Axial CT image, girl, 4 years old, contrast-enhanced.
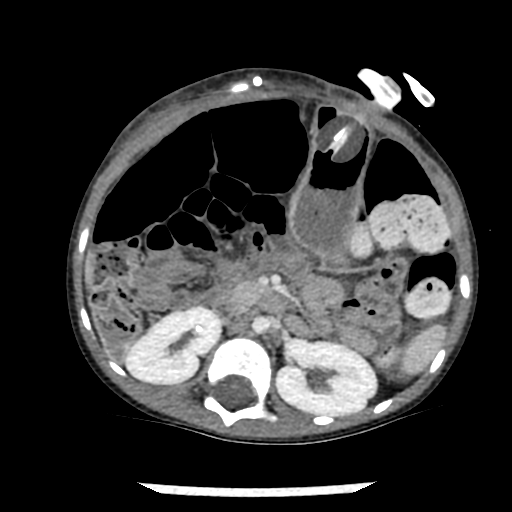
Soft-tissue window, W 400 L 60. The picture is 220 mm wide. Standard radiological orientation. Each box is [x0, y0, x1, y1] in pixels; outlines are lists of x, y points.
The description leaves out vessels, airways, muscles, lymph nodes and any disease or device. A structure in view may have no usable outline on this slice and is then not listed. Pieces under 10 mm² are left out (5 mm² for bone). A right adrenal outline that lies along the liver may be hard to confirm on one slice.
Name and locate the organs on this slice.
- Spinal canal: [214, 375, 256, 411]
- Liver: [85, 250, 92, 284]
- Spleen: outline 434,325 443,326 445,331 444,340 440,349 420,371 410,375 403,374 400,371 400,363 406,347 418,334
- Stomach: outline 323,103 359,116 371,130 370,148 358,189 344,262 311,250 295,237 290,227 290,211 310,161 316,110
- Pancreas: [230, 280, 265, 305]
- Duodenum: [212, 295, 238, 324]; [257, 289, 288, 312]
- Small intestine: outline 215,172 237,180 255,194 287,198 289,230 316,257 312,269 320,275 356,276 372,270 378,257 405,255 407,265 400,297 403,313 401,337 386,341 366,358 342,342 295,334 282,320 289,304 294,303 303,316 308,318 309,315 301,298 279,272 266,272 240,280 228,293 215,297 208,307 195,304 168,311 142,309 134,293 132,277 145,258 145,234 174,214 184,199 204,187
- Large intestine: outline 269,96 293,97 305,113 309,154 298,186 288,196 258,193 239,179 212,171 206,183 187,194 173,213 151,226 143,235 143,259 131,274 131,288 144,319 144,330 128,348 123,363 115,363 104,348 87,302 94,263 90,235 102,199 135,158 191,115 219,104; outline 380,134 398,140 417,155 447,211 456,257 456,289 449,311 432,320 413,324 406,317 402,295 409,257 405,253 393,252 357,260 348,252 368,159; [371, 341, 406, 375]
- Right kidney: outline 194,306 211,310 221,323 218,340 205,356 197,356 199,364 195,373 179,383 159,385 133,376 125,365 125,357 132,346 166,315 177,310 186,311
- Left kidney: outline 292,338 334,342 361,355 373,369 377,380 376,392 367,399 365,407 349,415 329,416 308,413 288,404 276,389 275,377 278,370 287,364 283,344
- Skeleton: [79, 229, 88, 251]; [81, 309, 90, 329]; [110, 362, 124, 375]; outline 237,338 255,342 263,349 269,359 269,387 262,401 262,409 266,416 240,418 227,426 218,413 204,405 208,397 213,398 231,413 255,406 259,402 258,394 251,380 244,375 229,373 214,382 211,382 208,377 208,369 217,349 222,344; [314, 416, 332, 424]; [374, 400, 391, 413]; [430, 350, 444, 372]; [460, 275, 469, 297]
- Outer skin contour: outline 243,68 276,68 316,76 342,84 383,110 409,119 443,160 463,196 477,253 477,294 468,332 453,363 431,393 409,412 380,427 338,439 293,445 240,443 209,437 158,421 128,404 99,378 76,340 66,291 68,247 84,196 110,147 139,113 160,98 204,78